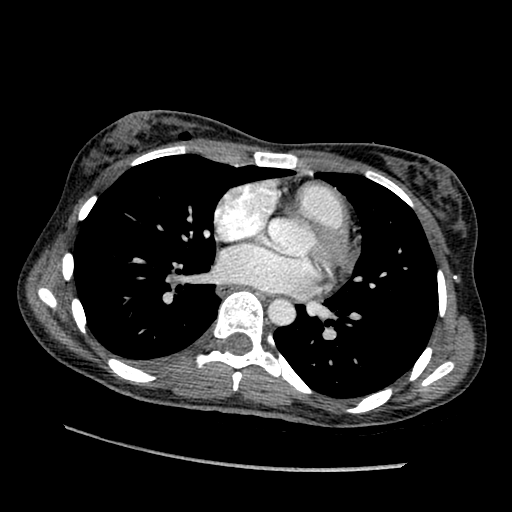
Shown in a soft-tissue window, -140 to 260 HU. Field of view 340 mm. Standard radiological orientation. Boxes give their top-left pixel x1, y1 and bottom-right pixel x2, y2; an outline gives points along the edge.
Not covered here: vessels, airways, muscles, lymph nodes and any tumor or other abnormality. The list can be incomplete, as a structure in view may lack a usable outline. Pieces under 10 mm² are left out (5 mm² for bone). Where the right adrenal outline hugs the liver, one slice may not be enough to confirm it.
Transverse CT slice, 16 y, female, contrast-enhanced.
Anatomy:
- Right breast: outline [144, 109, 195, 114, 225, 124, 239, 134, 230, 141, 196, 138, 145, 147, 110, 162, 89, 183, 79, 184, 70, 179, 68, 175, 75, 158, 94, 136, 121, 118]
- Right lung: outline [181, 154, 195, 154, 235, 168, 252, 165, 279, 168, 290, 173, 229, 188, 215, 206, 212, 229, 203, 232, 206, 238, 212, 235, 215, 242, 215, 255, 209, 269, 201, 273, 179, 273, 176, 270, 182, 265, 175, 262, 165, 276, 169, 289, 161, 298, 166, 304, 174, 299, 178, 285, 214, 286, 219, 304, 214, 320, 203, 333, 186, 347, 167, 355, 147, 359, 124, 357, 100, 343, 88, 326, 74, 279, 74, 246, 83, 221, 100, 195, 124, 172, 150, 160]
- Heart: outline [292, 176, 307, 176, 327, 183, 347, 200, 355, 212, 359, 223, 360, 250, 345, 281, 326, 297, 307, 301, 266, 293, 243, 283, 212, 281, 210, 273, 217, 253, 214, 215, 222, 196, 236, 186]
- Esophagus: x1=216 y1=284 x2=235 y2=297
- Spinal canal: x1=224 y1=332 x2=252 y2=354
- Left lung: outline [321, 172, 362, 176, 392, 192, 413, 211, 435, 263, 437, 312, 423, 350, 390, 383, 350, 397, 335, 397, 313, 389, 297, 373, 274, 340, 274, 333, 279, 328, 295, 322, 299, 307, 309, 318, 316, 318, 321, 323, 321, 339, 329, 342, 338, 336, 337, 323, 353, 328, 353, 321, 364, 318, 357, 311, 339, 313, 340, 309, 332, 310, 326, 304, 349, 282, 357, 284, 365, 279, 354, 272, 362, 253, 363, 238, 356, 208, 336, 185, 318, 175] with a hole [384, 270, 388, 274, 383, 278, 378, 278, 379, 273] with a hole [368, 281, 376, 283, 372, 290, 367, 286] with a hole [352, 355, 361, 366, 359, 373, 351, 360]
- Left breast: outline [353, 144, 379, 144, 405, 150, 431, 158, 450, 169, 464, 188, 474, 211, 474, 252, 463, 258, 451, 255, 438, 222, 421, 200, 391, 174, 349, 157, 345, 151]
- Bones: x1=38 y1=288 x2=56 y2=307; x1=62 y1=253 x2=73 y2=279; x1=71 y1=299 x2=85 y2=331; x1=79 y1=196 x2=96 y2=219; outline [111, 359, 115, 359, 126, 365, 140, 370, 152, 376, 154, 379, 146, 382, 137, 382, 123, 378, 110, 367, 108, 362]; outline [180, 146, 184, 147, 184, 151, 182, 153, 171, 153, 155, 157, 140, 163, 132, 164, 133, 161, 137, 158, 150, 152]; outline [241, 291, 254, 295, 261, 305, 261, 348, 276, 359, 281, 355, 308, 387, 309, 393, 301, 392, 281, 374, 275, 376, 258, 364, 252, 363, 236, 368, 216, 360, 205, 362, 199, 366, 198, 357, 206, 356, 213, 351, 242, 356, 252, 350, 251, 338, 242, 331, 235, 331, 224, 338, 216, 337, 214, 334, 222, 304, 230, 295]; x1=232 y1=372 x2=242 y2=389; x1=254 y1=152 x2=296 y2=167; x1=268 y1=336 x2=273 y2=344; outline [387, 389, 391, 391, 389, 397, 377, 407, 363, 412, 348, 411, 352, 408, 355, 408, 365, 398]; outline [368, 171, 374, 172, 395, 184, 407, 195, 411, 200, 412, 205, 407, 203, 386, 186, 369, 178, 366, 175, 366, 172]; outline [427, 348, 431, 349, 429, 361, 421, 373, 415, 379, 411, 380, 410, 377, 413, 367, 422, 353]; outline [446, 362, 451, 362, 453, 365, 453, 367, 446, 374, 425, 386, 422, 385, 422, 382, 428, 376]; x1=438 y1=271 x2=446 y2=315
- Skin surface: outline [142, 110, 197, 114, 262, 140, 282, 144, 382, 144, 422, 154, 447, 167, 467, 192, 477, 223, 473, 275, 485, 319, 486, 344, 482, 363, 470, 384, 448, 402, 406, 421, 360, 429, 331, 429, 250, 414, 212, 413, 144, 403, 111, 391, 56, 360, 34, 337, 20, 312, 17, 284, 22, 266, 54, 211, 72, 162, 82, 147, 111, 123]